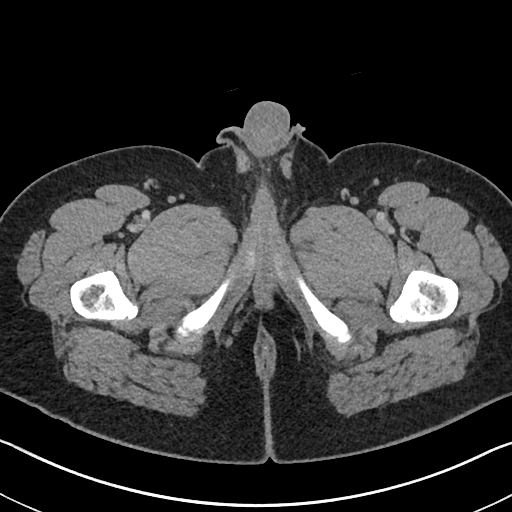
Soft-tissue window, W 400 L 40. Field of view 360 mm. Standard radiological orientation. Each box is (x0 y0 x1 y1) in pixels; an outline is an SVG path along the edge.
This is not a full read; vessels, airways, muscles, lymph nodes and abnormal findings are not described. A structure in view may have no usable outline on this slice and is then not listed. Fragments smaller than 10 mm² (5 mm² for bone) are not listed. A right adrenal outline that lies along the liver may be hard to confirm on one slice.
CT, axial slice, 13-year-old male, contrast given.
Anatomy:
- Right proximal femur: outline M107 270H111L117 276L125 296L137 306L138 313L135 318L130 320L90 319L79 315L74 310L70 300L72 284L82 278Z
- Left proximal femur: outline M415 269L450 278L456 283L458 301L454 311L449 316L433 321L399 323L390 317V306L398 298L408 274Z
- Other bones: outline M224 284L225 290L209 319L201 327L197 329H187L184 333H182L180 331V328L183 325L186 316L204 304Z; outline M301 282L332 314L344 323L349 336L347 340L340 341L336 336L329 333L319 324L300 286Z
- Outer skin contour: outline M260 102H274L282 106L305 135L330 154L374 142L402 144L474 170L511 199L510 398L424 437L364 455L297 465L274 462L215 465L150 455L102 441L0 393L1 212L41 176L70 162L108 150L159 146L194 158L201 156L224 130L239 124Z